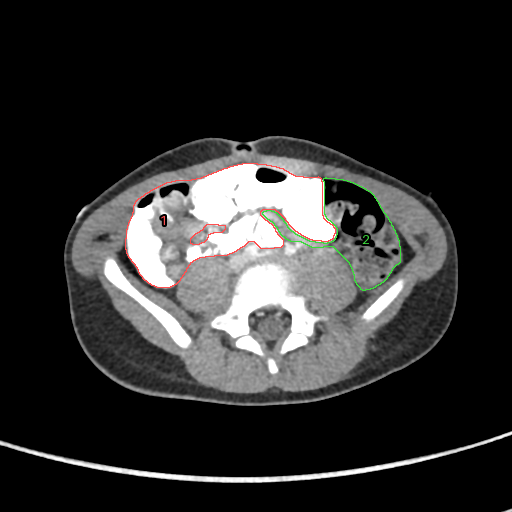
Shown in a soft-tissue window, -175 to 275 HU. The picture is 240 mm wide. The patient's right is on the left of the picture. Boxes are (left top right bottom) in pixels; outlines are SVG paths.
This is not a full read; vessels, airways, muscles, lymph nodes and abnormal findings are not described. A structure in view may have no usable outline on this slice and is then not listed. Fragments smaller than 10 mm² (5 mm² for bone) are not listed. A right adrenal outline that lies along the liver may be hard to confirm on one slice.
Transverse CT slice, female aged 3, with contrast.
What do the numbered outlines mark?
1: small intestine
2: large intestine
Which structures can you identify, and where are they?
[{"structure": "small intestine", "location": ["outline M242 163L266 164L283 168L296 176L320 177L322 214L335 228L333 238L328 241L309 239L295 231L274 209H263L260 214L283 239L281 247L260 248L249 241L227 255L194 260L180 280L170 287H156L144 280L125 249L126 229L135 201L166 182L200 178Z with a hole M207 224L224 225L225 228L221 232L210 233L203 242L191 243L190 239Z"], "area": "33.9 cm²"},
{"structure": "large intestine", "location": ["outline M325 177L347 180L370 191L395 230L400 246V262L383 282L373 288L360 289L349 263L332 246L311 247L300 241H290L262 214L266 210L276 212L292 231L310 241H332L337 229L324 214Z"], "area": "13.9 cm²"},
{"structure": "bones", "location": ["outline M109 259L115 262L124 277L136 290L170 314L177 321L189 337L190 341L187 346L182 347L177 344L162 324L149 311L108 279L104 272V268L106 262Z", "outline M265 263L276 264L281 268L289 291L301 297L307 311L316 318L307 341L285 352L281 349L290 333L292 316L281 305H263L254 309L247 317L249 334L259 345L261 353L239 347L230 334L212 324L216 317L224 314L230 307L236 287L245 272L253 266Z", "(268 360 276 372)", "outline M399 281L402 283V286L396 296L377 315L371 319H366L364 317V314L368 308L380 296Z"]},
{"structure": "skin surface", "location": ["outline M271 136L300 138L327 146L404 182L438 204L453 233L457 253L455 306L443 335L423 356L381 379L334 397L304 403L224 405L145 395L116 383L89 359L72 323L64 253L78 214L118 180L172 148L204 138L250 141Z"]}]